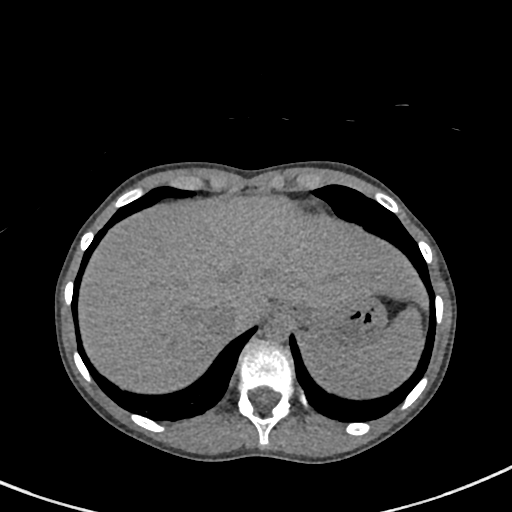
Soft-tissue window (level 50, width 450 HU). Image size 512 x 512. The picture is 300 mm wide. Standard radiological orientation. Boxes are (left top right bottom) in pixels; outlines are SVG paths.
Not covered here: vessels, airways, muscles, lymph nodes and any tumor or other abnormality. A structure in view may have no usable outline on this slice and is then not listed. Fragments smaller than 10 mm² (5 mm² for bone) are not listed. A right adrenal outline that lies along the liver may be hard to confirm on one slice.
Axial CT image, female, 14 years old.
On this slice:
Spinal canal: outline M260 387L272 389L277 394V400L275 404L268 411H258L253 407L251 403V392L256 388Z. The right lung is at (73 297 77 313); outline M165 186L168 188H174L176 190L187 191L190 194L184 197H162L153 204L143 207L138 211H134L116 221L111 226H109L93 248L81 272V265L83 262L85 252L89 248L95 236L106 226L109 220L123 206L141 198L155 188H163Z; outline M251 330L253 331L237 356L227 386L219 400L202 413L178 419H153L119 405L96 382L81 352V349L100 376L122 392L141 396H164L185 390L199 380L233 340Z. Left lung: outline M431 307L434 310L435 331L427 366L419 380L394 407L374 419L341 421L321 413L310 403L296 376L291 340L293 339L297 345L301 361L309 377L326 394L354 402L376 400L389 396L407 382L418 369L426 347Z; outline M325 186H344L355 190L395 215L417 245L425 261L429 276L430 294L418 270L400 248L387 239L365 229L363 225L339 217L328 202L314 193Z. Heart: outline M301 199L316 202L321 206L325 214L312 215L303 211L296 204L297 201Z. The esophagus is at outline M271 300H280L286 302L291 309L290 317L269 315L266 313L264 311V308L266 304Z. Liver at outline M260 195L287 196L304 214L329 216L393 246L417 274L427 295V310L409 299L371 292L319 307H302L271 297L263 303L259 318L232 337L204 371L180 389L166 393H139L124 389L103 375L92 362L82 341L78 297L88 262L106 233L118 222L169 201Z. The spleen is at outline M410 304L419 310L422 317V344L413 369L398 386L377 397L351 398L333 393L315 380L301 352L300 332L327 346H367L382 337Z. Stomach: outline M366 295L374 296L383 306L387 316L386 326L382 333L367 343L356 346L325 343L306 334L294 321L295 309L330 308Z. The bones are at (64 283 72 302); (74 355 88 378); (80 233 92 248); (116 190 140 206); (132 415 161 431); outline M263 349L279 352L286 359L291 373V391L288 397L289 406L287 412L271 427L265 443L260 441V435L255 424L241 412L239 407L243 361L247 356H252Z with a hole M258 385H268L282 396L274 408L272 416L263 420L253 414L246 394L249 389Z; (347 423 368 435); (377 194 397 211); (404 380 425 407); (419 242 431 261); (436 297 443 320). The skin surface is at outline M307 161L346 164L379 181L427 231L441 253L455 296V330L447 367L427 403L401 428L376 445L350 457L325 463L272 457L224 461L189 459L148 445L109 423L85 400L70 379L56 334L58 280L68 253L85 223L122 183L155 166L210 162L258 169Z.